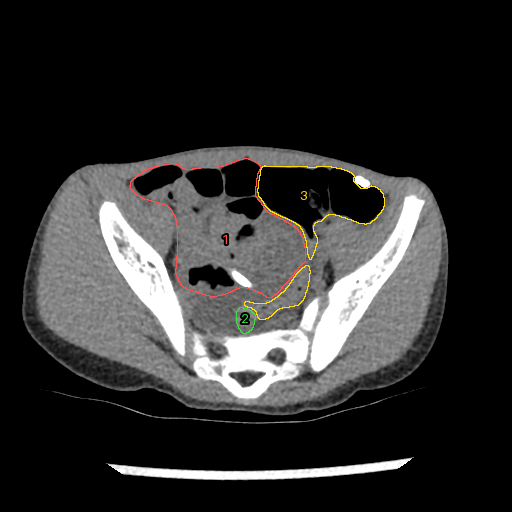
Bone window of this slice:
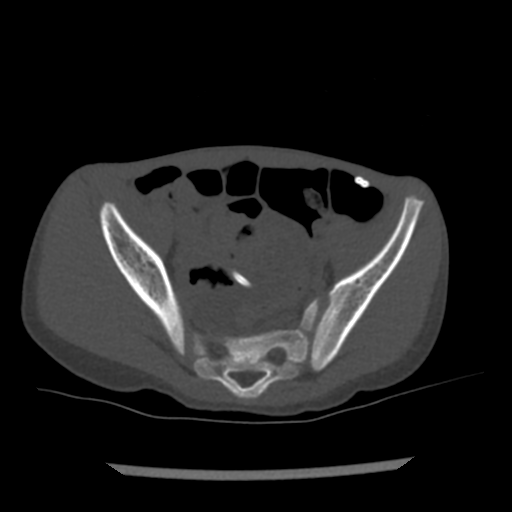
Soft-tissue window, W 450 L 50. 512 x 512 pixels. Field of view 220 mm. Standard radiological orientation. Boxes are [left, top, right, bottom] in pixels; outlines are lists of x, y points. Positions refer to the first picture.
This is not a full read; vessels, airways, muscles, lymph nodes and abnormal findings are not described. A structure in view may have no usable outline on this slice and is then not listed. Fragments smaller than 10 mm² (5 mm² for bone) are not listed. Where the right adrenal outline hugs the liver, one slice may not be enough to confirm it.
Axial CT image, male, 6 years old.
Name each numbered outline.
1: small intestine
2: rectum
3: large intestine
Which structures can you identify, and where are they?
- Small intestine: outline 243,158 260,165 255,195 268,212 298,229 303,237 305,261 272,297 246,287 217,296 186,289 175,273 177,226 174,215 166,205 135,194 130,189 130,181 144,170 163,164 176,163 191,169 222,166; 27.9 cm²
- Large intestine: outline 305,265 309,266 309,281 305,296 298,305 280,308 271,316 265,319 259,319 253,309 244,305 245,301 254,303 265,303 270,301 285,289 295,274; outline 264,165 331,166 347,170 354,175 353,180 361,188 371,185 380,189 384,197 383,209 366,224 334,214 316,222 313,230 317,243 309,259 300,227 270,211 258,196 260,169; 14.0 cm²
- Rectum: [236, 307, 255, 333]
- Bones: outline 106,201 115,204 129,226 163,261 183,320 182,355 174,347 158,318 134,292 112,259 99,219 100,208; outline 296,329 302,331 309,342 306,358 295,364 297,373 294,376 272,382 257,397 240,398 219,381 199,376 194,369 194,362 201,357 194,352 195,335 198,336 205,355 211,361 218,362 229,355 224,344 226,338 with a hole 276,348 286,354 281,365 274,364 266,358 267,353 with a hole 239,371 261,371 263,375 251,385 242,386 229,375 231,372; [300, 299, 318, 330]; outline 410,195 424,202 402,258 372,298 337,354 323,368 315,370 310,363 311,346 316,326 329,303 329,291 337,281 364,265 382,248 396,226 404,199
- Skin surface: outline 208,148 269,148 312,154 376,174 411,178 432,194 447,236 447,291 437,336 425,358 410,374 396,383 361,393 319,411 295,415 252,415 194,409 154,391 109,389 77,375 41,347 26,325 22,290 36,231 64,181 76,171 94,164 142,162